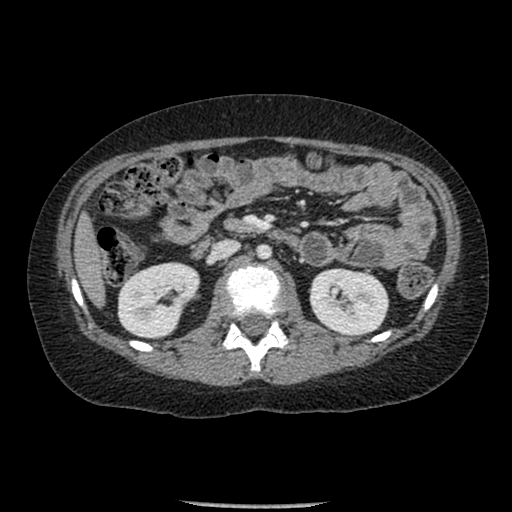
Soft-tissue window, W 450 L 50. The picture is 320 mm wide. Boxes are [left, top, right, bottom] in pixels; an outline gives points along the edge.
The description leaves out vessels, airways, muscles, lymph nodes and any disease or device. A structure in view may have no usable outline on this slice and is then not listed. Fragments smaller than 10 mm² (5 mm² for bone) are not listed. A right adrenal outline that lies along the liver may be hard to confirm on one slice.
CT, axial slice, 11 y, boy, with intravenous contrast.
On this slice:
The liver is at outline 83,209 90,220 93,230 103,283 104,304 101,309 94,304 86,293 80,282 74,264 74,237 78,218; area 7.4 cm². Large bowel: [96, 226, 145, 287]; outline 173,155 189,158 190,162 177,182 166,191 164,199 148,215 137,218 117,218 101,212 98,194 103,186 121,171 139,162; [304, 151, 330, 169]; [397, 262, 433, 299]; area 27.8 cm². Right kidney: outline 166,262 178,262 193,268 198,275 199,285 183,306 180,320 169,335 155,339 134,335 122,327 118,318 117,297 120,288 129,277 140,270; area 18.3 cm². Small bowel at outline 203,153 232,153 248,159 284,156 311,172 320,172 335,165 352,167 383,162 394,170 405,171 423,189 435,213 436,233 425,258 407,259 393,269 367,269 338,260 324,266 311,265 296,250 303,234 316,232 334,246 339,246 345,242 343,232 354,226 378,223 396,228 400,221 398,201 396,199 388,206 347,212 340,208 354,193 352,191 325,194 298,185 275,183 270,191 251,203 220,213 210,222 206,232 190,243 155,240 160,222 167,214 167,202 172,191 194,168 196,157; area 65.1 cm². Duodenum: outline 207,236 216,237 212,241 208,250 201,258 191,258 190,252 192,247 197,242; [270, 230, 297, 246]; area 2.6 cm². Pancreas: [223, 218, 254, 233]; area 1.4 cm². Vertebral canal: [241, 315, 267, 335]. The left kidney is at outline 332,269 364,272 381,283 387,295 388,306 379,326 368,333 347,335 336,332 319,321 310,304 310,287 318,274; area 16.6 cm². The bone is at [72, 281, 82, 303]; [131, 342, 150, 351]; outline 273,324 276,324 278,326 285,337 286,343 281,347 270,347 260,358 259,368 257,370 252,368 252,364 248,355 241,347 227,348 224,344 232,326 235,326 240,334 251,344 257,345 267,334; [228, 266, 278, 313]; [373, 332, 388, 341]; [425, 287, 437, 307]. Body surface (skin) at outline 234,94 301,94 373,110 425,139 462,178 483,222 489,261 489,299 473,349 460,368 441,385 409,401 360,411 252,411 193,419 97,405 75,394 56,375 40,343 26,283 32,233 50,191 82,154 120,126 177,104.